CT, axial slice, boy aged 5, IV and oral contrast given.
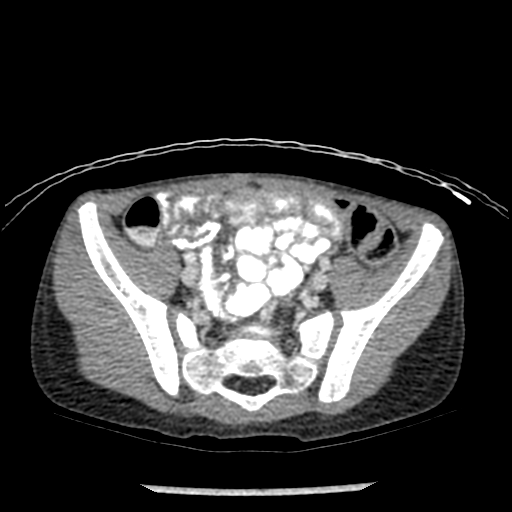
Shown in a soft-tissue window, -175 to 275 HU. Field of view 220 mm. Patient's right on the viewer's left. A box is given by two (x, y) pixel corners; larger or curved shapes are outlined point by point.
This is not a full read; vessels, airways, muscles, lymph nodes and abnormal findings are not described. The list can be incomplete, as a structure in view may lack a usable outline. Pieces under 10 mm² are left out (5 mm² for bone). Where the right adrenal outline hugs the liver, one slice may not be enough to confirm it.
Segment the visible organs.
Large intestine: (121, 194)-(162, 250); outline (324, 193) (339, 194) (370, 204) (391, 221) (397, 233) (399, 248) (389, 262) (377, 268) (370, 268) (357, 259) (350, 248) (345, 222) (321, 197). Small intestine at outline (162, 188) (207, 192) (263, 189) (311, 198) (328, 208) (339, 220) (343, 228) (343, 244) (340, 248) (324, 252) (306, 279) (291, 293) (268, 302) (247, 317) (224, 324) (208, 311) (200, 297) (200, 250) (180, 250) (164, 239) (164, 206) (152, 193). Bones at outline (87, 202) (95, 204) (104, 239) (126, 275) (145, 294) (166, 306) (167, 324) (177, 354) (179, 383) (174, 395) (168, 393) (157, 380) (134, 323) (91, 262) (78, 212); outline (326, 312) (333, 318) (327, 345) (323, 354) (313, 360) (317, 371) (315, 376) (296, 392) (278, 394) (258, 409) (249, 410) (217, 391) (202, 393) (194, 389) (183, 376) (182, 362) (189, 349) (177, 331) (179, 313) (193, 322) (199, 345) (208, 351) (215, 351) (236, 339) (260, 339) (268, 341) (281, 355) (304, 358) (299, 345) (299, 326) with a hole (228, 373) (268, 373) (277, 379) (278, 384) (264, 394) (247, 396) (221, 385) (220, 377); (244, 326)-(269, 335); outline (425, 223) (435, 227) (443, 238) (433, 259) (421, 277) (388, 310) (373, 330) (356, 362) (344, 396) (336, 401) (320, 400) (319, 392) (328, 360) (344, 324) (341, 312) (367, 307) (390, 289) (417, 247). The skin surface is at outline (211, 172) (279, 172) (309, 176) (408, 202) (437, 214) (453, 236) (464, 294) (463, 356) (457, 379) (447, 396) (432, 409) (414, 417) (318, 441) (274, 437) (238, 440) (170, 437) (81, 415) (50, 399) (34, 375) (30, 330) (46, 256) (69, 205) (92, 189) (135, 186) (169, 177).